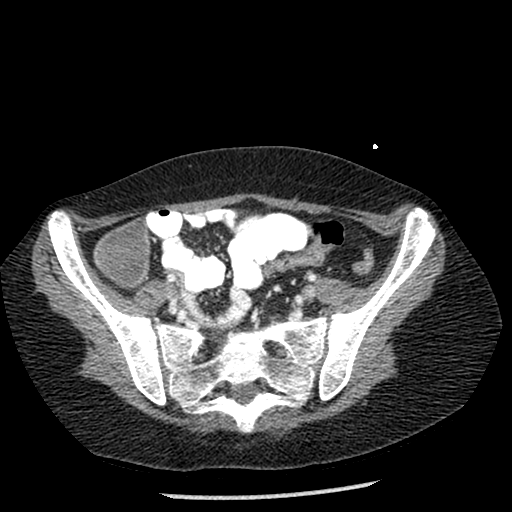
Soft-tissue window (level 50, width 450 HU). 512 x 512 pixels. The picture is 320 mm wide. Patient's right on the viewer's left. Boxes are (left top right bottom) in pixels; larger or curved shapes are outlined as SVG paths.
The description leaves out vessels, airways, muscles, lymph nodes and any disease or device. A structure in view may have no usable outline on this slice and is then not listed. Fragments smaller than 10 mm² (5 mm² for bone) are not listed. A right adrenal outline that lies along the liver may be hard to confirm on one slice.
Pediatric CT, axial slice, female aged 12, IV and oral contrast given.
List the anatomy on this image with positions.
Small intestine: outline M160 207L173 208L185 214L237 208L242 211L239 220L255 214L282 212L304 221L309 238L302 249L282 250L263 264L261 286L245 290L251 305L239 324L227 331L211 330L188 315L180 297L177 277L160 262L161 242L147 226L144 217L147 212Z. Large intestine at outline M138 217L143 218L149 237V270L144 282L138 288L126 289L110 281L100 272L93 259V251L105 233Z; outline M330 218L340 220L343 223L345 239L341 245L332 249L319 265H300L283 271H276L268 274L264 273V267L267 263L288 254L300 252L309 245L311 242L308 231L310 223Z; outline M366 246H370L372 248L375 257V263L372 269L367 273L359 274L353 271L350 267L354 262L364 255L363 249Z. The bones are at outline M54 212H62L69 219L79 256L99 292L118 311L149 319L156 336L162 375L165 395L162 405L152 401L137 388L114 333L95 306L84 298L62 269L48 229V222Z; outline M298 316L301 322L324 317L327 324L321 356L313 364L311 386L304 390L308 392L305 399L291 397L298 393L295 389L280 391L261 376L239 383L220 380L195 404L184 407L182 400L170 393L169 380L173 372L164 363L157 325L194 332L214 330L239 334L264 330Z; outline M264 393L281 396V399L284 398L292 403L296 402V404L292 406L286 404H276L265 409L255 419L253 426L249 431L241 429V427L238 426L236 420L231 415L219 410H209L202 413H194L202 405L212 406V403H205L220 396H224L227 399H232L236 403L244 406L252 401L258 394Z; outline M416 208L427 214V220L434 229L431 244L418 265L378 310L367 327L347 383L330 398L323 400L319 393V381L328 352L327 337L331 317L338 312L349 313L360 308L381 287L398 256L407 217Z. Skin surface at outline M241 146H292L338 156L421 192L442 211L484 273L500 314L499 331L487 363L467 398L453 413L398 443L334 463L280 471L212 469L184 472L151 469L98 455L80 441L54 412L32 379L16 344L1 297V262L36 219L62 198L104 186L176 156Z.